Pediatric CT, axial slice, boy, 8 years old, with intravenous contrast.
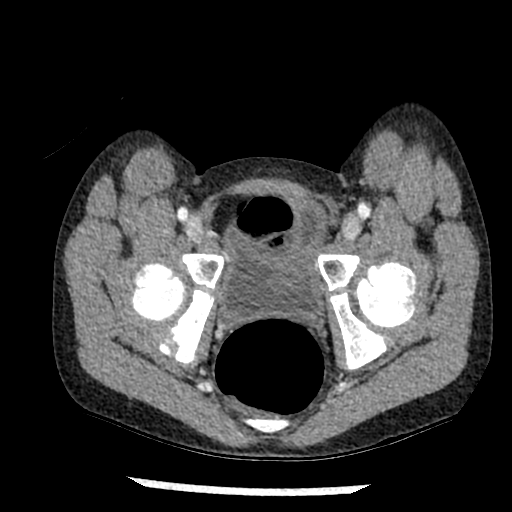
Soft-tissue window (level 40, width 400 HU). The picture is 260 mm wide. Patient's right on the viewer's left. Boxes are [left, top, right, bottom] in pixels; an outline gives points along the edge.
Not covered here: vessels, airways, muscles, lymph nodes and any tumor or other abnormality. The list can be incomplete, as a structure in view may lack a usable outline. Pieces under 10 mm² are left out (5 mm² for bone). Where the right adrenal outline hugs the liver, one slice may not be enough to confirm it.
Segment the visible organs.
The large intestine is at outline 260,194 280,197 287,201 295,211 297,238 292,251 284,258 270,260 258,255 231,222 232,209 238,200. Urinary bladder at outline 296,199 318,203 325,215 325,227 311,259 320,313 315,317 277,313 227,317 221,305 223,281 231,261 226,243 227,230 232,227 258,258 267,262 286,260 294,252 299,237. Rectum: outline 268,316 302,323 317,338 325,357 324,383 316,399 301,413 284,418 264,418 240,411 219,393 212,377 214,357 225,337 246,321. The right femoral head is at outline 150,263 160,264 167,268 181,282 183,287 181,302 177,309 170,316 160,320 144,317 135,309 133,303 133,294 136,289 134,277 143,265. Left femoral head: outline 388,262 400,264 412,272 415,283 411,292 411,300 415,309 408,319 397,325 380,326 373,323 363,312 358,299 357,288 364,278 368,278 369,268 377,268. Other bones: outline 196,290 206,292 211,297 212,304 205,320 193,358 188,362 183,362 176,358 178,344 173,338 172,329 188,309; outline 186,254 214,254 222,258 223,266 215,284 212,287 208,287 203,284 197,283 192,278 187,266 182,259; [250, 420, 285, 431]; outline 322,254 348,254 356,256 358,258 359,261 346,284 334,289 331,289 328,286 318,266 318,258; outline 344,293 347,296 350,310 354,316 368,329 379,335 383,339 385,345 385,349 379,355 355,368 351,368 347,364 341,329 331,302 333,296. The skin surface is at outline 402,103 424,106 449,130 469,172 489,246 491,348 478,380 452,415 348,455 307,461 263,461 217,457 176,447 92,413 74,400 60,377 54,355 54,258 60,226 70,199 85,170 105,146 127,132 146,130 160,136 202,167 253,157 287,158 332,167 347,156 378,117.